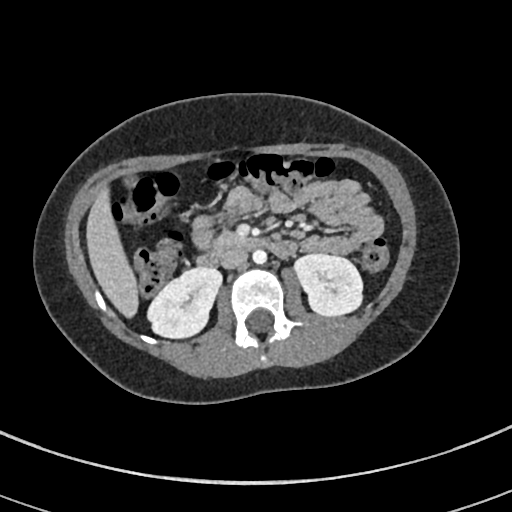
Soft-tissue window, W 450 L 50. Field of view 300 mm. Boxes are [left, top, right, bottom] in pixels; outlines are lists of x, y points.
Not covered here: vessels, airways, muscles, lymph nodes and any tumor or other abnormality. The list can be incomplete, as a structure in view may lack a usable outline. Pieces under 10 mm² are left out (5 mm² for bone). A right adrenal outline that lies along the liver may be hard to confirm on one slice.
Axial CT, female, 6 years old, with contrast.
On this slice:
Liver: outline 106,184 109,212 137,286 138,306 131,317 124,315 108,297 94,273 88,254 88,216 94,201; area 12.5 cm². Large bowel: outline 160,170 172,170 181,179 182,188 175,209 163,219 145,226 127,226 118,223 112,215 110,203 120,194 132,188 140,178; [132, 229, 185, 301]; outline 259,152 280,153 286,161 296,157 314,160 320,156 328,156 335,161 336,168 325,177 310,179 304,188 294,195 288,195 278,187 267,194 262,194 240,177 211,181 205,175 206,166 211,162 238,160; [361, 236, 390, 272]; area 33.5 cm². The gallbladder is at [123, 174, 137, 185]. Right kidney at outline 197,267 217,270 223,279 208,312 206,325 196,334 180,339 156,334 151,328 152,322 146,316 149,305 171,280; area 13.0 cm². Small bowel at outline 341,178 357,180 371,197 367,205 373,206 384,220 384,230 366,240 355,252 343,255 301,253 299,244 308,236 349,236 351,226 348,223 327,225 299,208 273,213 268,206 244,213 230,227 226,228 221,223 214,225 212,243 207,249 200,251 191,242 192,220 200,214 216,214 229,190 236,185 242,184 263,197 276,188 292,198 312,182; area 24.3 cm². Duodenum at outline 250,237 264,238 272,242 291,240 297,245 297,250 290,257 286,259 280,259 265,247 256,247 249,251 243,249 230,249 225,251 221,255 219,258 219,264 215,268 201,266 196,263 196,258 199,255 209,251 214,246 231,244 244,238; area 4.5 cm². Pancreas at [214, 231, 239, 244]. The vertebral canal is at [246, 306, 273, 333]. Left kidney at outline 316,253 341,256 354,265 363,284 362,301 356,309 340,315 327,316 316,313 310,307 308,296 294,269 294,262 302,256; area 11.6 cm². The bone is at [96, 292, 105, 309]; [141, 336, 155, 343]; outline 251,271 269,272 275,277 282,291 284,316 289,321 299,322 300,324 292,326 285,338 270,341 276,333 274,315 269,309 258,306 244,320 248,335 256,341 257,346 243,347 236,343 237,319 232,307 232,289 235,281 240,276. Body surface (skin) at outline 229,92 273,92 319,100 365,120 409,148 434,173 449,200 459,239 457,276 444,308 421,341 394,363 365,377 329,387 275,391 219,403 195,405 148,399 127,391 102,374 70,343 50,317 34,276 36,227 42,209 63,173 107,131 140,112 162,104.